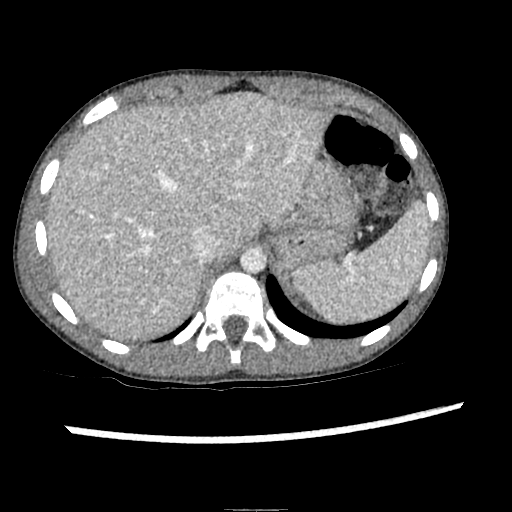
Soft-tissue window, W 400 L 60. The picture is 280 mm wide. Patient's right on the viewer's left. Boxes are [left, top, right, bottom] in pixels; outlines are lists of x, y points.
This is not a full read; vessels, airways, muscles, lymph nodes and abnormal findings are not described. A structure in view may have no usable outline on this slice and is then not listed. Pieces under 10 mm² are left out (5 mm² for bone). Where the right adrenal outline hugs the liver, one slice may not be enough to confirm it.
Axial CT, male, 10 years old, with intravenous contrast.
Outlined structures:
The liver is at outline 244,91 255,92 275,102 327,113 307,181 288,218 277,223 265,223 250,244 231,254 221,249 219,240 212,233 205,229 198,231 193,237 192,247 203,267 199,297 190,313 165,333 124,340 96,330 71,303 57,278 50,254 50,199 68,151 88,130 120,111 142,106 186,107. The vertebral canal is at [224, 316, 247, 340]. Left lung: outline 270,275 277,282 287,301 298,312 316,322 328,324 330,326 353,326 355,324 363,324 365,322 377,320 397,308 399,308 399,311 386,323 362,335 356,335 354,337 315,337 313,335 307,335 287,325 276,314 266,290 266,280. Stomach: outline 316,161 334,168 347,182 355,208 353,235 341,253 329,258 304,261 290,268 272,249 268,231 290,218 304,194. Left adrenal at [281, 266, 296, 295]. Spleen at outline 417,199 426,209 428,241 420,272 406,296 388,311 361,321 335,323 321,316 294,287 290,276 292,271 307,263 326,260 334,260 347,268 362,251 394,226. Large bowel: outline 331,109 350,112 377,123 407,158 416,192 401,213 392,216 377,214 354,181 323,154 320,137. Bone: [35, 221, 47, 254]; [40, 160, 59, 193]; outline 53,293 56,293 63,298 72,309 77,319 75,323 72,323 67,320 55,307 52,301; outline 109,97 113,98 117,108 103,117 85,124 83,120 86,114 97,104; [103, 339, 128, 354]; outline 198,312 201,312 203,316 203,321 196,328 193,334 187,340 180,344 174,343 174,338 188,326; outline 230,272 249,276 259,287 262,296 263,319 275,339 275,346 271,350 265,351 254,341 245,341 243,336 248,328 248,318 234,313 221,321 225,334 224,339 210,341 203,351 196,346 197,339 206,322 205,307 210,298 212,286 221,276; [230, 350, 240, 363]; outline 269,309 272,310 275,317 280,322 289,328 306,336 309,340 308,342 304,345 296,344 287,338 266,318 266,312; [361, 326, 389, 345]; [400, 134, 417, 158]; outline 432,259 436,261 437,266 435,275 428,286 421,291 419,289 421,275 429,261; [426, 192, 438, 220]. Body surface (skin) at outline 174,69 296,70 340,78 369,90 385,101 418,137 435,166 445,193 447,255 441,281 426,310 412,328 379,357 346,372 291,381 209,385 140,381 109,371 73,349 27,305 16,281 13,242 24,189 44,148 76,111 104,90 138,76.